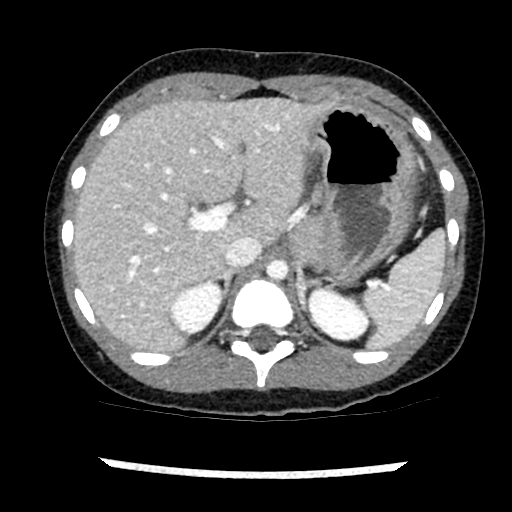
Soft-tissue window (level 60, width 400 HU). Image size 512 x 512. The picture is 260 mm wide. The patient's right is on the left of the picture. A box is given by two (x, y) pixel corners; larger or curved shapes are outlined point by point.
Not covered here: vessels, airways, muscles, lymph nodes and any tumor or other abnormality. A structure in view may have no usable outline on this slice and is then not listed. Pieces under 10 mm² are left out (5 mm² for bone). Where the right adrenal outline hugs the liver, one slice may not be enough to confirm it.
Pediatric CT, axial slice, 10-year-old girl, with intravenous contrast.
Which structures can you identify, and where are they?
| Label | Position |
|---|---|
| Spinal canal | outline (261, 324) (269, 327) (276, 336) (276, 342) (266, 349) (258, 349) (254, 345) (251, 337) (252, 329) (255, 326) |
| Liver | outline (248, 99) (284, 99) (300, 104) (327, 99) (336, 101) (311, 129) (302, 193) (287, 215) (286, 228) (267, 246) (251, 236) (228, 241) (222, 248) (224, 263) (220, 276) (190, 285) (173, 297) (167, 316) (171, 325) (186, 339) (181, 350) (155, 351) (130, 346) (107, 327) (78, 281) (75, 222) (92, 166) (111, 138) (144, 110) (183, 100) (229, 102) |
| Spleen | outline (439, 228) (443, 229) (445, 236) (443, 272) (425, 313) (415, 327) (398, 342) (383, 349) (369, 349) (367, 343) (377, 327) (364, 306) (364, 292) (367, 289) (387, 288) (392, 269) |
| Stomach | outline (340, 104) (363, 108) (395, 126) (413, 150) (418, 174) (415, 208) (406, 236) (349, 285) (338, 283) (328, 271) (329, 232) (322, 154) (310, 148) (317, 122) |
| Pancreas | outline (312, 215) (323, 215) (326, 220) (326, 261) (322, 266) (306, 265) (301, 260) (293, 259) (288, 247) (287, 239) (291, 230) (301, 220) |
| Right adrenal gland | (222, 269)-(238, 298) |
| Left adrenal gland | outline (298, 264) (302, 272) (303, 278) (305, 280) (321, 280) (321, 284) (308, 286) (306, 288) (304, 298) (306, 309) (304, 310) (301, 308) (296, 289) (296, 266) |
| Right kidney | outline (207, 282) (214, 282) (221, 289) (219, 307) (212, 320) (203, 329) (192, 333) (184, 333) (172, 322) (170, 316) (172, 304) (183, 291) |
| Left kidney | outline (315, 288) (330, 288) (356, 304) (366, 314) (368, 319) (368, 325) (364, 333) (351, 341) (340, 341) (330, 337) (314, 326) (308, 312) (308, 299) |
| Bones | (61, 220)-(74, 246); (71, 167)-(86, 188); (74, 288)-(95, 323); (100, 114)-(119, 135); outline (135, 352) (162, 353) (169, 356) (169, 359) (165, 363) (155, 366) (143, 365) (134, 361) (132, 358) (131, 356); outline (237, 340) (245, 342) (253, 351) (260, 355) (263, 355) (271, 351) (278, 343) (284, 340) (287, 340) (293, 344) (293, 350) (287, 355) (280, 358) (271, 366) (265, 377) (264, 384) (262, 386) (259, 386) (257, 384) (258, 378) (254, 363) (245, 356) (239, 355) (232, 351) (231, 347) (233, 343); outline (250, 282) (271, 282) (283, 292) (292, 311) (292, 317) (286, 324) (281, 327) (276, 327) (261, 322) (250, 327) (242, 327) (234, 321) (232, 313) (236, 296) (240, 290); (353, 351)-(387, 364); (412, 117)-(430, 140); (425, 293)-(443, 323); (439, 169)-(454, 190); (447, 219)-(458, 245) |
| Skin surface | outline (191, 48) (318, 52) (363, 60) (403, 79) (438, 115) (473, 168) (484, 215) (483, 259) (475, 310) (462, 344) (444, 366) (407, 387) (347, 409) (274, 417) (237, 417) (157, 407) (127, 399) (102, 384) (82, 364) (62, 328) (46, 272) (44, 214) (52, 176) (72, 138) (120, 81) (153, 58) |